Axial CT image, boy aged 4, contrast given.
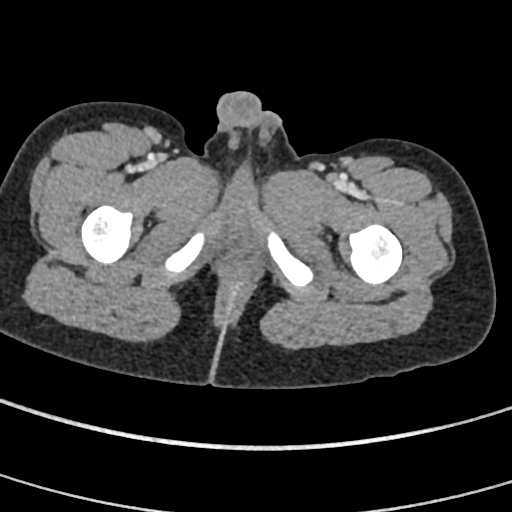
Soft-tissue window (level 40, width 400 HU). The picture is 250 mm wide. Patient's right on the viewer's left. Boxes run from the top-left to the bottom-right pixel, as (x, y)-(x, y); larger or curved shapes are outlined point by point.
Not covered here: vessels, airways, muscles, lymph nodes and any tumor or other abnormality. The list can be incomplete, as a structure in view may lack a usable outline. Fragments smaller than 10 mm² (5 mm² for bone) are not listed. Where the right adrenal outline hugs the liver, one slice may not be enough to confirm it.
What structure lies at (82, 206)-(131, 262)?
Right proximal femur.
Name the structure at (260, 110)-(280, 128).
Gonad (testis).
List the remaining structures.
Left proximal femur: (351, 225)-(400, 282)
Other bones: outline (199, 233) (203, 235) (203, 242) (197, 255) (193, 260) (181, 271) (175, 272) (169, 270) (166, 267) (166, 261) (173, 254) (179, 251) (195, 235); outline (271, 233) (274, 233) (280, 239) (287, 251) (294, 258) (300, 261) (310, 270) (312, 277) (306, 284) (302, 286) (297, 286) (293, 284) (287, 278) (275, 261) (268, 246) (268, 238)
Skin surface: outline (233, 92) (251, 94) (276, 112) (283, 119) (281, 123) (291, 142) (304, 152) (328, 152) (362, 140) (391, 138) (424, 146) (457, 170) (479, 211) (495, 280) (493, 320) (475, 349) (445, 364) (349, 387) (317, 391) (240, 392) (176, 387) (109, 375) (54, 359) (1, 337) (1, 175) (29, 134) (49, 116) (64, 108) (86, 102) (120, 101) (144, 104) (168, 113) (193, 142) (200, 143) (214, 127) (221, 100)